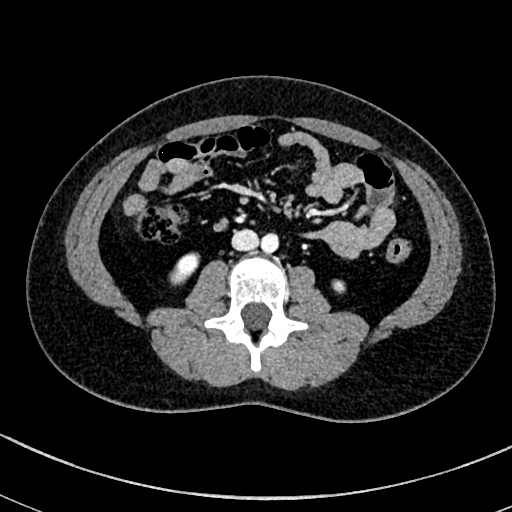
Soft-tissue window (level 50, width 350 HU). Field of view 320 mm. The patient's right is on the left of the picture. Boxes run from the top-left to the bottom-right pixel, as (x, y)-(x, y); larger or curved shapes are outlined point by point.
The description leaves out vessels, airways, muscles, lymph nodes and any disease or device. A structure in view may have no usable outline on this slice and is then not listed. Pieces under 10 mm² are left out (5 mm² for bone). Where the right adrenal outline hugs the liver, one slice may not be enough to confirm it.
Axial CT image, girl, 10 years old, contrast given.
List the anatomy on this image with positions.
- Small intestine: outline (132, 193) (139, 193) (143, 195) (148, 200) (148, 202) (131, 215) (127, 216) (123, 211) (122, 202) (128, 195); outline (245, 125) (264, 127) (272, 134) (272, 140) (263, 147) (249, 151) (246, 157) (226, 153) (213, 156) (209, 161) (213, 174) (176, 193) (165, 194) (156, 189) (146, 192) (138, 187) (146, 164) (156, 156) (156, 150) (160, 145) (179, 139) (198, 143) (206, 136) (232, 134) (237, 128); outline (290, 131) (304, 131) (315, 137) (329, 152) (333, 167) (342, 161) (352, 164) (363, 151) (375, 152) (387, 162) (395, 178) (392, 208) (396, 224) (377, 247) (363, 250) (356, 258) (350, 259) (337, 255) (320, 238) (294, 234) (319, 230) (334, 219) (351, 222) (358, 228) (364, 223) (369, 226) (370, 218) (367, 215) (361, 219) (353, 218) (359, 206) (367, 200) (362, 183) (345, 190) (335, 204) (305, 193) (316, 158) (304, 144) (283, 146) (278, 143) (277, 137); 46.3 cm²
- Large intestine: outline (171, 201) (182, 202) (189, 208) (190, 218) (185, 227) (184, 237) (175, 243) (160, 243) (139, 238) (133, 230) (133, 219) (136, 213) (146, 206) (164, 204); outline (393, 236) (400, 236) (407, 240) (411, 245) (410, 253) (407, 259) (398, 264) (393, 264) (387, 261) (385, 255) (388, 241); 10.1 cm²
- Right kidney: outline (190, 251) (196, 251) (201, 255) (200, 264) (196, 271) (183, 285) (174, 287) (169, 283) (167, 275) (176, 261) (182, 255); 3.1 cm²
- Left kidney: (330, 277)-(347, 294)
- Bones: outline (252, 258) (266, 260) (282, 272) (286, 290) (282, 302) (283, 313) (288, 319) (306, 325) (304, 329) (291, 331) (281, 344) (263, 349) (259, 355) (260, 367) (257, 370) (252, 368) (250, 351) (243, 343) (230, 341) (222, 330) (205, 325) (206, 321) (220, 318) (229, 311) (232, 272) (239, 263) with a hole (252, 300) (264, 302) (272, 312) (268, 332) (257, 347) (243, 331) (240, 315) (242, 307)
- Skin surface: outline (252, 75) (317, 82) (378, 106) (427, 140) (451, 166) (473, 198) (485, 224) (493, 257) (493, 320) (483, 351) (473, 367) (437, 399) (395, 417) (362, 423) (325, 421) (261, 405) (156, 413) (123, 407) (85, 391) (53, 365) (38, 343) (26, 301) (28, 258) (42, 212) (62, 179) (102, 137) (153, 102) (212, 80)